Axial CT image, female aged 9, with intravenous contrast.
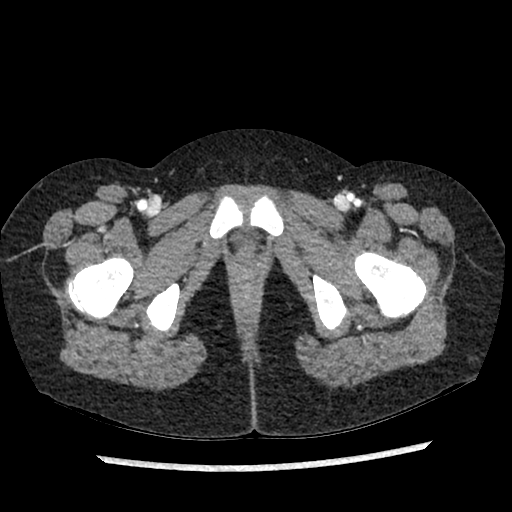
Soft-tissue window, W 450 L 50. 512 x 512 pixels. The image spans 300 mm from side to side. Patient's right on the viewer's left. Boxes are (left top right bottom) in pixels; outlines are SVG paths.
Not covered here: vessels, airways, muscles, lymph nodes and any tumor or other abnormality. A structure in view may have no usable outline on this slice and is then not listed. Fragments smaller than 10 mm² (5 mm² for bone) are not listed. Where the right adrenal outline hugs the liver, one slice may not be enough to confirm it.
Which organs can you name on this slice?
Right proximal femur, urinary bladder, rectum and left proximal femur.
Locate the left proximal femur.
Outline M366 253L405 266L415 272L424 286L421 301L402 315L393 317L386 315L355 269L356 260Z; 9.6 cm².
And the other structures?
- Right proximal femur: outline M110 258L126 261L131 266L132 278L112 310L105 316L96 317L76 306L70 297L68 286L80 271Z; 9.1 cm²
- Urinary bladder: (231 227 258 253); 2.0 cm²
- Rectum: (238 282 253 305); 1.1 cm²
- Other bones: (146 283 179 330); outline M225 196L231 198L237 205L238 209L242 213V222L240 225H236L230 228L222 236L214 238L210 235V226L220 203Z; (250 196 283 235); (313 275 346 329)
- Skin surface: outline M244 128L291 134L356 164L395 160L426 166L454 179L471 193L501 239L503 276L491 337L481 364L470 380L383 421L331 435L297 439L249 434L232 439L198 440L143 433L62 405L37 386L22 358L1 298V225L16 205L41 179L68 164L110 158L148 166L198 138Z